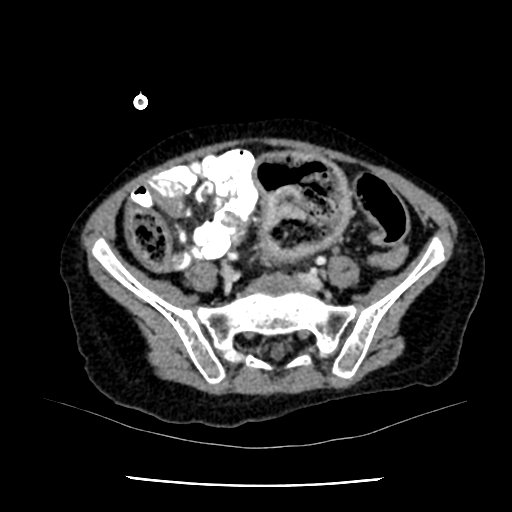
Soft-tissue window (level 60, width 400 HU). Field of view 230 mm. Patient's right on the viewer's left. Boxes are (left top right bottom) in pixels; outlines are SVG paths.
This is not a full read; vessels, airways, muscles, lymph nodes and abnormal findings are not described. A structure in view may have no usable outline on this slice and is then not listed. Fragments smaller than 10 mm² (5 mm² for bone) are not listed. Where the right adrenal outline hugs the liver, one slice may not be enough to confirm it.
Transverse CT slice, girl, 3 years old, contrast-enhanced.
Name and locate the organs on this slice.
Large intestine: outline M128 198L142 208H154L167 223L172 248V264L167 272L157 273L150 271L130 251L124 230L125 207Z; outline M274 150L308 152L335 162L347 178L351 209L315 189L303 187L297 183H288L272 189L260 207L258 204L260 195L252 179V170L264 152Z; outline M362 170H369L386 180L399 194L407 208L410 231L404 241L408 245V257L406 262L396 269H375L366 261L369 254L387 252L392 248L373 245L366 237L377 228L365 217L352 191L353 179Z. The small intestine is at outline M232 148L248 150L255 158L250 178L257 199L250 216L248 234L241 244L223 257L203 259L186 269L172 271L174 247L168 222L152 204L149 207L138 204L130 191L160 172Z with a hole M199 179L202 182L194 191V197L199 204L210 202L214 217L194 229L193 243L188 244L187 234L177 221L192 215V207L186 204L185 195L191 192Z. Rectum at outline M290 185L311 190L339 204L348 212L349 220L342 234L320 251L298 261L273 262L260 253L259 219L269 195Z. The bones are at outline M100 238L105 241L125 269L144 287L173 306L192 312L202 335L223 369L224 376L218 382L210 383L205 378L188 353L179 334L166 317L116 279L96 258L92 249Z; outline M296 292L311 296L326 305L353 306L356 309L354 316L339 334L337 345L332 351L322 354L316 335L308 329L269 334L243 330L234 333L231 338V347L240 357L232 361L224 356V350L214 345L211 332L197 314L199 308H220L257 293L277 297Z; (245 355 270 369); (287 355 309 367); outline M435 237L441 242L444 258L408 286L387 309L378 322L367 350L355 372L348 378L334 373V363L353 331L360 313L387 295L413 271Z. Skin surface: outline M270 118H301L336 128L435 187L465 214L481 245L484 275L454 370L444 380L432 385L347 397L274 419L227 428L167 423L113 402L90 380L76 342L60 265L64 242L71 227L86 206L124 168L161 140L197 126Z.